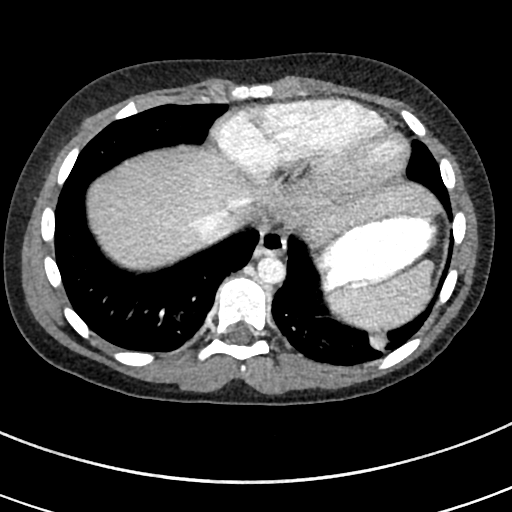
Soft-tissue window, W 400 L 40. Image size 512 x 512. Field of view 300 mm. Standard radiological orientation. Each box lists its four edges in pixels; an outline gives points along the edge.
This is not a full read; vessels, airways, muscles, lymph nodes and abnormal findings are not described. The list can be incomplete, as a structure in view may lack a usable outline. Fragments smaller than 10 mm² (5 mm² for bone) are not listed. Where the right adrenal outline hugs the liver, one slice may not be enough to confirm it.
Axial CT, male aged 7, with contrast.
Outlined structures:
- Right lung: outline (168, 104) (221, 104) (225, 108) (211, 122) (201, 141) (179, 141) (144, 149) (123, 158) (88, 183) (83, 193) (83, 218) (97, 253) (117, 272) (139, 278) (165, 272) (238, 235) (255, 234) (256, 241) (247, 262) (221, 279) (211, 306) (193, 333) (187, 337) (175, 330) (184, 338) (180, 345) (165, 351) (131, 349) (100, 335) (74, 308) (56, 260) (56, 207) (80, 153) (91, 140) (117, 120) with a hole (136, 301) (138, 303) (134, 313) (126, 320) (127, 313) with a hole (164, 306) (164, 321) (155, 329) (157, 312) with a hole (179, 309) (184, 313) (182, 321) (176, 322) (171, 315); about 66.4 cm² on this slice
- Liver: outline (180, 144) (206, 147) (234, 173) (263, 190) (302, 184) (330, 197) (348, 197) (411, 181) (435, 199) (440, 213) (429, 215) (405, 211) (381, 215) (352, 225) (313, 249) (279, 223) (261, 220) (163, 269) (149, 272) (118, 269) (102, 254) (88, 229) (84, 209) (86, 189) (101, 174) (137, 154); about 77.9 cm² on this slice
- Heart: outline (320, 95) (355, 98) (391, 115) (402, 126) (410, 143) (405, 172) (391, 183) (354, 194) (330, 195) (302, 182) (266, 188) (242, 176) (208, 145) (213, 123) (234, 107); about 54.0 cm² on this slice
- Spinal canal: outline (234, 322) (246, 322) (250, 326) (252, 331) (252, 337) (249, 342) (245, 344) (235, 344) (228, 339) (228, 327)
- Esophagus: outline (265, 228) (274, 228) (281, 230) (285, 233) (287, 240) (286, 254) (284, 259) (269, 254) (256, 259) (252, 257) (260, 240) (260, 232); about 2.9 cm² on this slice
- Left lung: outline (294, 242) (302, 245) (303, 259) (313, 277) (312, 292) (317, 309) (317, 312) (311, 315) (313, 318) (362, 333) (366, 343) (378, 353) (376, 357) (347, 365) (333, 363) (327, 358) (320, 361) (293, 345) (291, 336) (280, 328) (272, 312) (272, 303) (286, 281) (288, 252) with a hole (303, 325) (311, 329) (306, 341) (299, 337) with a hole (321, 336) (331, 344) (329, 351) (317, 347) (316, 340); outline (420, 316) (422, 316) (423, 318) (419, 326) (402, 343) (397, 346) (393, 346) (392, 341) (389, 337) (389, 332) (404, 327); outline (415, 141) (420, 142) (429, 151) (439, 169) (439, 176) (447, 193) (447, 206) (445, 206) (439, 197) (428, 186) (420, 181) (411, 179) (408, 176) (407, 169) (412, 156) (412, 144); about 22.2 cm² on this slice
- Stomach: outline (399, 214) (434, 218) (437, 235) (432, 247) (417, 261) (381, 281) (325, 294) (316, 262) (318, 251) (356, 226); about 21.9 cm² on this slice
- Spleen: outline (427, 258) (432, 264) (429, 300) (408, 322) (390, 329) (361, 329) (343, 323) (328, 309) (325, 300) (328, 295) (373, 286); about 15.6 cm² on this slice
- Skeleton: outline (46, 208) (49, 208) (51, 210) (54, 218) (53, 235) (50, 239) (47, 240) (43, 238) (41, 233) (41, 219); outline (47, 257) (49, 257) (55, 263) (59, 272) (60, 280) (59, 283) (55, 286) (48, 279) (45, 271) (44, 261); outline (74, 149) (77, 150) (77, 155) (73, 165) (64, 180) (61, 183) (59, 183) (57, 179) (59, 169) (68, 154); outline (67, 308) (73, 311) (85, 324) (88, 331) (86, 337) (80, 334) (68, 321) (64, 312); outline (125, 352) (148, 354) (152, 357) (152, 359) (151, 361) (143, 365) (129, 365) (123, 363) (115, 356) (116, 354); left=116, top=102, right=136, bottom=117; outline (215, 339) (228, 345) (248, 347) (262, 340) (267, 344) (268, 350) (265, 353) (259, 353) (243, 359) (239, 359) (222, 352) (212, 353) (201, 359) (199, 357) (200, 353); outline (240, 278) (253, 281) (264, 293) (266, 315) (263, 326) (259, 330) (248, 323) (242, 316) (237, 321) (229, 324) (223, 331) (218, 332) (219, 294) (221, 288) (226, 283); outline (258, 86) (270, 87) (271, 93) (264, 96) (248, 95) (245, 97) (239, 97) (232, 93) (236, 88) (244, 87) (249, 90) (253, 87); outline (416, 339) (419, 340) (419, 343) (411, 353) (393, 365) (384, 368) (381, 367) (383, 361) (392, 352) (408, 342); left=402, top=111, right=424, bottom=135; outline (443, 159) (448, 161) (454, 174) (455, 181) (452, 187) (448, 187) (444, 183) (442, 178) (440, 164); outline (452, 270) (454, 270) (456, 273) (455, 283) (450, 295) (443, 302) (441, 301) (440, 293) (448, 274); outline (459, 213) (461, 213) (465, 219) (465, 231) (461, 241) (458, 243) (454, 238) (452, 226) (456, 215)
- Outer skin contour: outline (302, 52) (362, 56) (408, 73) (451, 111) (479, 155) (493, 199) (493, 254) (481, 299) (448, 345) (426, 366) (379, 391) (340, 401) (300, 405) (185, 403) (135, 397) (82, 379) (44, 359) (24, 338) (10, 311) (1, 284) (1, 237) (20, 173) (61, 107) (95, 79) (135, 64) (187, 58) (257, 58)